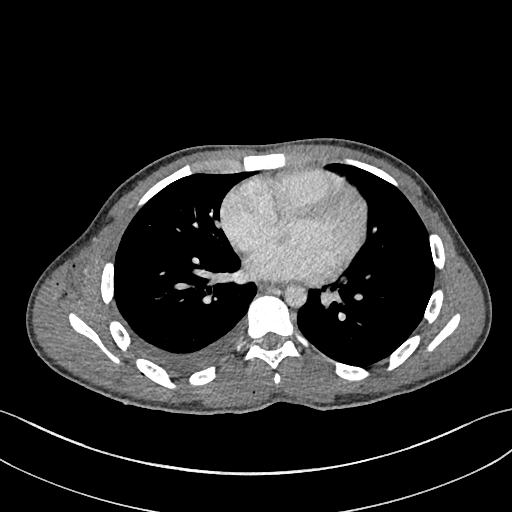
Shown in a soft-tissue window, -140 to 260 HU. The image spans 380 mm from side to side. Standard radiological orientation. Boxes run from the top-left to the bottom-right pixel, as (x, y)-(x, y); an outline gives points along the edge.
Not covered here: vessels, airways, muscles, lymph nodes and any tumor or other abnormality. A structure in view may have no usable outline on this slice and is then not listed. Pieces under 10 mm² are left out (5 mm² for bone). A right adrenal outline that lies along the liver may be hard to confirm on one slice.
Axial CT image, 15 y, boy, with contrast.
On this slice:
Right lung at outline (242, 173) (245, 176) (223, 196) (217, 218) (214, 218) (212, 207) (207, 213) (227, 239) (239, 259) (239, 266) (234, 271) (210, 271) (199, 267) (200, 259) (194, 255) (190, 261) (196, 266) (190, 271) (206, 280) (205, 294) (201, 298) (203, 304) (218, 299) (214, 294) (217, 284) (232, 282) (243, 286) (253, 283) (255, 294) (247, 304) (247, 310) (228, 331) (193, 351) (172, 351) (147, 341) (133, 329) (118, 308) (114, 296) (116, 253) (126, 229) (151, 198) (181, 178) (193, 174) with a hole (178, 281) (193, 283) (197, 289) (175, 290) (172, 286); (206, 287)-(210, 292). The heart is at outline (318, 169) (339, 175) (362, 198) (366, 221) (361, 245) (339, 274) (322, 283) (301, 284) (261, 277) (242, 260) (224, 231) (221, 222) (224, 198) (236, 185) (254, 176). Esophagus: outline (262, 281) (285, 284) (286, 286) (284, 290) (277, 287) (270, 287) (267, 290) (262, 290) (259, 287). Vertebral canal at outline (268, 332) (275, 333) (279, 338) (279, 342) (277, 346) (274, 348) (268, 348) (263, 344) (263, 336). Left lung at outline (335, 164) (364, 170) (388, 182) (406, 198) (427, 233) (433, 263) (433, 284) (421, 319) (388, 355) (368, 365) (351, 365) (330, 357) (298, 326) (298, 313) (308, 301) (310, 291) (319, 292) (319, 302) (325, 310) (333, 302) (344, 303) (339, 286) (348, 282) (354, 259) (368, 238) (378, 230) (377, 225) (369, 224) (370, 208) (366, 198) (344, 173) (332, 168) with a hole (357, 291) (363, 294) (362, 300) (352, 298) with a hole (339, 311) (346, 314) (342, 322) (337, 318). The bone is at outline (71, 313) (78, 317) (97, 334) (104, 347) (119, 360) (117, 363) (113, 361) (93, 340) (74, 329) (69, 319) (69, 315); outline (108, 263) (110, 263) (113, 266) (113, 292) (111, 299) (106, 303) (101, 295) (101, 276) (104, 267); outline (114, 321) (118, 322) (124, 328) (129, 336) (129, 344) (124, 350) (119, 347) (110, 332) (110, 324); outline (139, 359) (145, 359) (159, 366) (165, 371) (169, 380) (175, 386) (169, 388) (150, 379) (138, 368) (136, 361); outline (187, 165) (189, 166) (191, 172) (189, 174) (179, 177) (168, 183) (145, 202) (141, 204) (139, 203) (141, 198) (150, 188) (159, 181); outline (209, 367) (213, 367) (214, 369) (215, 376) (212, 380) (200, 385) (194, 385) (190, 382) (190, 377) (194, 373); outline (268, 154) (283, 154) (285, 159) (284, 164) (282, 166) (275, 168) (254, 170) (245, 169) (244, 158) (246, 156); outline (287, 341) (290, 341) (293, 344) (298, 355) (287, 355) (283, 357) (274, 368) (266, 361) (258, 357) (246, 359) (246, 355) (251, 346) (253, 345) (256, 345) (265, 350) (275, 350) (280, 348); outline (263, 296) (276, 297) (285, 305) (289, 315) (289, 321) (292, 325) (292, 332) (290, 335) (283, 336) (274, 331) (267, 331) (262, 336) (254, 338) (248, 333) (248, 312) (250, 306) (256, 299); (274, 374)-(280, 383); (297, 336)-(306, 345); outline (336, 363) (361, 368) (367, 373) (367, 375) (359, 380) (348, 380) (339, 376) (336, 373); outline (346, 160) (353, 160) (376, 167) (392, 177) (395, 180) (396, 184) (366, 169) (349, 163); outline (414, 336) (419, 337) (419, 342) (415, 349) (399, 365) (392, 369) (388, 369) (390, 365) (390, 356) (404, 342); outline (438, 290) (440, 290) (442, 293) (442, 305) (436, 318) (430, 322) (424, 315) (431, 296); outline (456, 314) (459, 315) (459, 321) (453, 331) (432, 350) (429, 350) (428, 346) (431, 342); outline (432, 235) (436, 235) (441, 240) (444, 248) (444, 263) (441, 268) (435, 264) (432, 256) (432, 250) (430, 246) (430, 236). Body surface (skin) at outline (311, 138) (351, 140) (378, 148) (413, 169) (437, 197) (477, 263) (489, 292) (489, 330) (469, 362) (422, 387) (364, 405) (316, 409) (280, 401) (242, 413) (196, 414) (150, 409) (117, 401) (61, 375) (37, 354) (26, 324) (28, 301) (34, 286) (56, 258) (84, 232) (112, 193) (131, 176) (152, 162) (185, 148) (215, 144) (277, 144).